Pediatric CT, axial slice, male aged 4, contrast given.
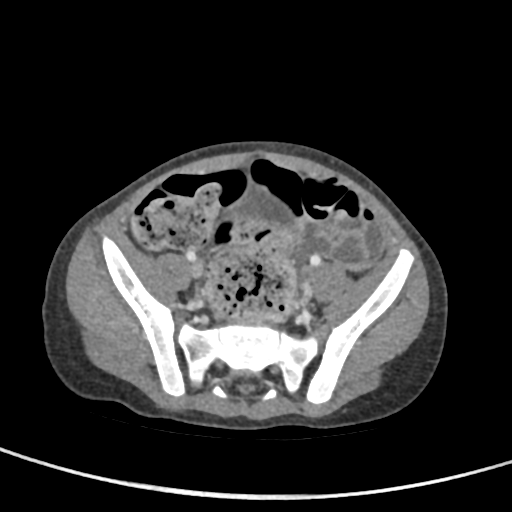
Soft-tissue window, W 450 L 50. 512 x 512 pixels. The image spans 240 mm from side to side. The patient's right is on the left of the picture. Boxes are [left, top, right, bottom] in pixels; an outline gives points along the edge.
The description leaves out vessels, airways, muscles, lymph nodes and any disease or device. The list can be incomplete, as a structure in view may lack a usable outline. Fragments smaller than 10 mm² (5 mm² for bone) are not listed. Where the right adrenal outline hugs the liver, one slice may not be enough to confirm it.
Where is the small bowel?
Outline 261,156 306,175 336,176 351,187 384,228 385,246 381,257 363,270 350,269 317,254 299,259 292,234 292,212 249,175 250,162.
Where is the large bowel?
Outline 227,168 241,168 247,175 248,185 238,201 218,212 211,230 224,218 276,226 292,239 289,255 252,244 217,249 211,244 211,232 207,243 194,250 154,252 135,240 130,225 132,210 167,176 175,172 203,173.
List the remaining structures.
Bladder: outline 252,184 257,185 280,202 289,211 292,218 290,224 282,226 253,219 240,220 235,219 231,215 230,209 244,197
Rectum: outline 236,246 264,248 280,255 293,267 295,292 290,312 284,321 229,321 211,309 204,289 206,266 220,250
Bone: outline 105,237 117,246 147,292 170,311 174,326 172,335 174,353 184,390 178,396 168,393 163,388 143,326 110,275 103,252; outline 185,324 200,331 234,325 268,327 299,341 313,338 317,343 317,350 303,367 298,386 293,391 286,386 284,373 278,362 253,371 247,368 234,369 216,357 204,369 201,380 196,381 190,377 189,363 178,340; [213, 386, 225, 397]; [264, 389, 275, 399]; outline 401,249 407,250 413,260 399,292 386,309 357,337 344,360 330,397 321,403 309,401 308,389 320,366 326,342 332,330 356,312 374,292 391,269
Body surface (skin): outline 243,141 298,144 349,164 391,199 432,250 447,294 445,342 429,383 400,411 376,421 335,429 209,429 152,419 116,404 80,397 69,390 54,372 43,341 42,303 50,264 71,227 92,208 171,160 205,146